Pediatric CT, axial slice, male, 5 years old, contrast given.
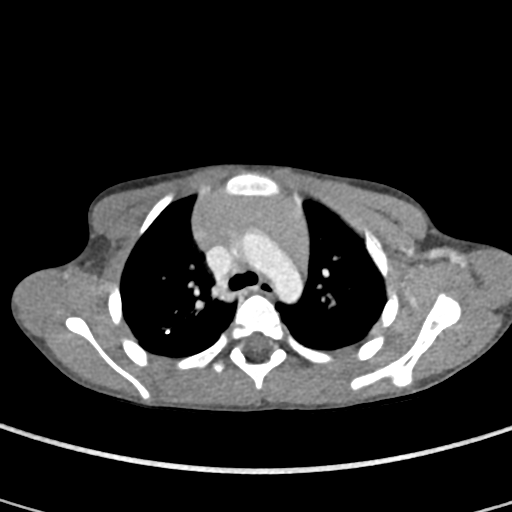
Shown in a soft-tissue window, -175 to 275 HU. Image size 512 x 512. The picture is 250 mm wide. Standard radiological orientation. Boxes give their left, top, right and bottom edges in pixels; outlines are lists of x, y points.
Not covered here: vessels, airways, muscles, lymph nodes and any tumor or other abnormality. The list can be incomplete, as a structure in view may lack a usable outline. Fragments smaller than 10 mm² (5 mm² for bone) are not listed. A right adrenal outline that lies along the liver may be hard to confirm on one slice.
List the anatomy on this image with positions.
Right lung: outline (190, 197) (192, 201) (185, 220) (185, 233) (189, 244) (201, 258) (208, 279) (198, 283) (190, 279) (185, 284) (194, 298) (188, 313) (197, 316) (206, 306) (206, 300) (201, 297) (202, 287) (207, 289) (207, 296) (212, 302) (233, 304) (235, 308) (227, 326) (204, 349) (189, 355) (164, 355) (149, 351) (140, 344) (124, 317) (120, 285) (126, 263) (145, 232) (171, 204) with a hole (174, 324) (177, 326) (167, 335) (159, 328). Thymus: outline (217, 189) (232, 196) (273, 198) (287, 194) (295, 200) (307, 229) (308, 257) (304, 278) (285, 250) (255, 225) (249, 225) (242, 232) (232, 231) (226, 247) (218, 244) (206, 249) (199, 247) (192, 227) (194, 210) (204, 195). The vertebral canal is at left=243, top=333, right=272, bottom=361. Esophagus: left=256, top=279, right=275, bottom=297. Left lung at outline (307, 202) (315, 202) (327, 209) (357, 237) (381, 280) (385, 297) (379, 315) (361, 338) (332, 349) (301, 343) (277, 309) (278, 304) (297, 304) (308, 281) (311, 236) (305, 209) with a hole (325, 291) (330, 291) (336, 299) (337, 304) (333, 308) (328, 309) (319, 300). Bone: outline (69, 317) (78, 317) (85, 322) (93, 338) (104, 353) (116, 365) (136, 379) (147, 391) (148, 397) (144, 398) (138, 389) (127, 378) (115, 370) (86, 338) (73, 332) (67, 327) (65, 322); left=108, top=288, right=121, bottom=323; left=123, top=340, right=146, bottom=366; outline (167, 196) (171, 197) (169, 202) (141, 232) (140, 230) (148, 214) (159, 201); outline (222, 335) (226, 339) (225, 344) (206, 364) (201, 367) (196, 366) (184, 369) (179, 367) (178, 364) (181, 361) (207, 350) (213, 346); left=214, top=364, right=222, bottom=371; left=226, top=174, right=277, bottom=195; outline (236, 347) (239, 348) (244, 357) (245, 362) (251, 365) (267, 363) (270, 360) (271, 355) (277, 349) (282, 350) (285, 353) (285, 357) (281, 362) (274, 366) (263, 377) (261, 386) (257, 388) (254, 380) (230, 357) (232, 350); left=233, top=295, right=282, bottom=339; outline (290, 338) (304, 348) (325, 354) (330, 358) (329, 360) (325, 362) (316, 362) (307, 358) (298, 352) (290, 344); outline (440, 294) (444, 294) (457, 302) (460, 308) (460, 315) (456, 322) (444, 328) (419, 356) (411, 370) (411, 381) (406, 385) (398, 386) (393, 382) (391, 376) (384, 376) (354, 389) (351, 386) (354, 379) (383, 368) (408, 352) (415, 343) (423, 323); left=358, top=336, right=383, bottom=360; outline (366, 232) (368, 232) (376, 239) (379, 243) (382, 252) (385, 255) (387, 264) (387, 271) (385, 275) (381, 271) (367, 247); left=382, top=294, right=398, bottom=326. Body surface (skin) at outline (212, 164) (277, 164) (384, 184) (412, 198) (445, 232) (510, 251) (510, 332) (480, 357) (436, 385) (401, 397) (325, 409) (240, 411) (153, 405) (101, 393) (74, 382) (49, 361) (21, 329) (12, 309) (16, 288) (31, 274) (68, 261) (82, 248) (88, 232) (90, 208) (105, 190) (136, 178).